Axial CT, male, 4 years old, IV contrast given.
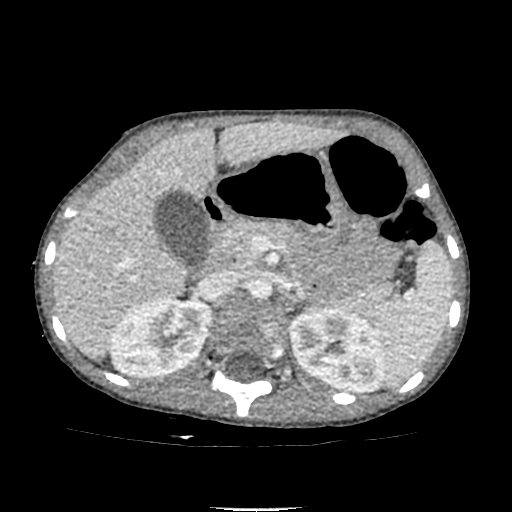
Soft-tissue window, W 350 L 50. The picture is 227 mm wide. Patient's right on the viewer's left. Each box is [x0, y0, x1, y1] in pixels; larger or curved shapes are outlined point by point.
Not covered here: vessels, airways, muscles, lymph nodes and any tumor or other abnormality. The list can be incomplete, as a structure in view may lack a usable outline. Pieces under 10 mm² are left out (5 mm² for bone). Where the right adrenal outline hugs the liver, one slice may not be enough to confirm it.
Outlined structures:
- Liver: outline 256,123 300,124 339,129 345,133 320,146 275,151 238,163 221,161 215,165 215,174 207,188 198,193 184,187 162,190 151,206 151,228 161,250 185,271 184,288 177,295 155,297 133,306 117,322 107,351 101,358 93,359 84,354 62,324 54,289 60,243 80,212 97,193 122,176 161,141 185,132 211,129 217,144 221,133 228,128; area 42.6 cm²
- Right kidney: outline 158,299 195,300 208,305 212,314 203,344 189,363 174,371 150,377 122,373 111,358 114,332 131,310; area 12.2 cm²
- Gallbladder: outline 173,188 183,189 192,194 207,212 211,227 211,250 207,261 200,267 188,268 178,263 162,248 156,237 152,224 154,204 163,192; area 7.3 cm²
- Duodenum: outline 206,191 209,191 213,195 218,204 227,214 229,219 223,234 221,260 214,270 209,270 206,268 213,250 213,228 211,217 207,208 199,197 200,194; area 2.1 cm²
- Stomach: outline 289,151 312,152 321,160 345,221 343,232 325,233 294,221 237,217 221,205 213,190 217,179 268,156; area 14.4 cm²
- Pancreas: outline 237,220 287,223 299,231 301,241 292,250 283,253 263,237 254,236 250,242 250,247 255,255 253,261 242,268 228,267 224,262 224,240 227,229; outline 379,283 389,283 394,286 395,297 380,303 370,318 364,317 353,311 329,305 325,302 327,299 333,296 345,294 359,288; area 7.4 cm²
- Vertebral canal: outline 246,349 255,351 260,354 265,362 264,373 257,379 247,382 234,379 226,369 226,362 228,358 233,353 239,350
- Small bowel: outline 351,219 368,222 380,240 403,250 395,274 390,280 332,294 319,303 312,302 306,297 300,282 290,274 285,259 302,243 306,232 341,235; area 11.9 cm²
- Left kidney: outline 330,308 361,317 377,336 384,374 375,390 357,392 331,385 307,372 297,361 290,337 292,321 299,314; area 12.1 cm²
- Large bowel: outline 348,134 364,136 398,157 411,189 437,223 436,237 412,250 381,239 371,222 349,211 334,184 326,159 327,148; area 14.7 cm²
- Spleen: outline 429,240 441,247 451,271 452,291 447,317 434,348 424,362 404,380 389,387 385,380 386,362 376,330 375,313 385,302 403,301 414,295 418,256; area 12.5 cm²
- Bone: [46, 243, 56, 264]; [53, 316, 65, 340]; [65, 209, 75, 216]; [106, 373, 128, 385]; outline 218,371 226,378 242,384 250,384 260,380 267,381 271,385 271,389 268,393 257,396 251,402 246,415 240,415 237,413 237,406 234,399 228,393 220,391 217,388 213,388 213,380 216,372; [333, 393, 354, 404]; [399, 372, 423, 392]; [416, 185, 429, 197]; [447, 236, 457, 258]; [449, 301, 458, 326]
- Body surface (skin): outline 318,108 362,110 396,124 419,149 449,206 467,254 469,307 459,346 439,378 412,401 362,423 343,427 278,429 165,415 114,399 78,377 49,344 38,316 34,289 38,245 48,220 64,196 125,132 158,116 184,110